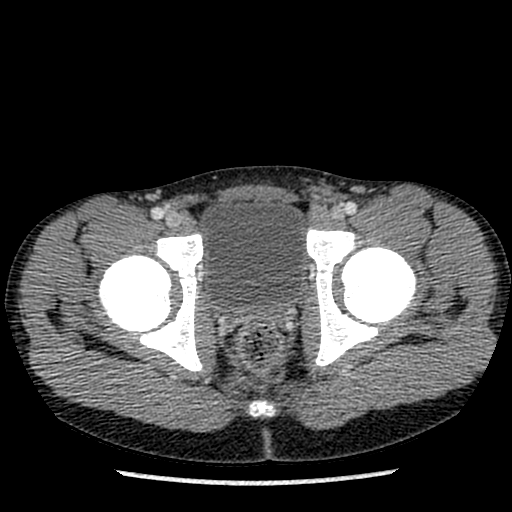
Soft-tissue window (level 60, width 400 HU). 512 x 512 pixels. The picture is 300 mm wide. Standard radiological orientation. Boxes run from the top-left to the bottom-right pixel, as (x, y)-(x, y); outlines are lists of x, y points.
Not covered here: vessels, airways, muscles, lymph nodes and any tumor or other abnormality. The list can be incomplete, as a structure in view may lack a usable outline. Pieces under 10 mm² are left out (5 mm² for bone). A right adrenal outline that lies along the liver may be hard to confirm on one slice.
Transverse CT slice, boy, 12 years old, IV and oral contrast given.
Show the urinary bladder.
Outline (221, 203) (281, 204) (302, 213) (306, 276) (301, 295) (293, 306) (234, 312) (209, 304) (201, 213) (207, 207).
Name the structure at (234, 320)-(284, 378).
Rectum.
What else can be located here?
Right femoral head: outline (130, 256) (143, 256) (156, 261) (170, 281) (167, 292) (170, 303) (168, 315) (162, 322) (144, 331) (133, 331) (119, 326) (108, 316) (99, 296) (100, 282) (106, 270) (119, 260)
Left femoral head: outline (370, 247) (387, 248) (401, 256) (415, 278) (415, 290) (408, 305) (394, 318) (378, 322) (365, 321) (348, 310) (344, 301) (345, 285) (341, 276) (347, 261) (356, 253)
Other bones: outline (193, 234) (199, 235) (202, 243) (202, 255) (194, 270) (197, 297) (193, 312) (193, 336) (201, 364) (200, 369) (195, 371) (187, 369) (166, 353) (147, 347) (140, 341) (143, 334) (172, 322) (183, 300) (180, 276) (158, 256) (157, 242) (161, 238); (251, 402)-(272, 414); outline (311, 230) (340, 230) (353, 235) (354, 247) (332, 269) (331, 294) (343, 314) (377, 329) (374, 336) (347, 349) (326, 365) (319, 365) (316, 362) (321, 329) (316, 262) (309, 255) (306, 243) (307, 235)
Skin surface: outline (262, 165) (301, 166) (364, 180) (418, 182) (457, 196) (486, 219) (510, 258) (510, 298) (491, 355) (465, 402) (449, 421) (416, 439) (363, 457) (315, 465) (228, 468) (172, 463) (106, 445) (67, 426) (34, 383) (20, 355) (4, 303) (10, 267) (25, 237) (47, 215) (86, 196) (151, 188) (221, 168)